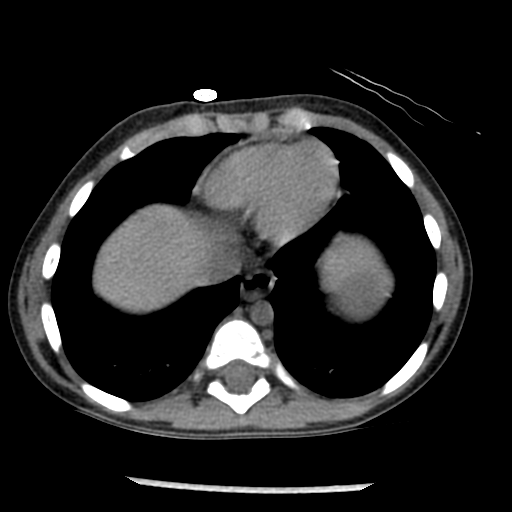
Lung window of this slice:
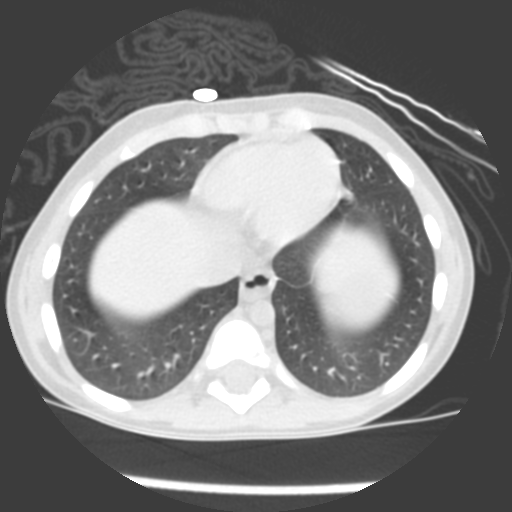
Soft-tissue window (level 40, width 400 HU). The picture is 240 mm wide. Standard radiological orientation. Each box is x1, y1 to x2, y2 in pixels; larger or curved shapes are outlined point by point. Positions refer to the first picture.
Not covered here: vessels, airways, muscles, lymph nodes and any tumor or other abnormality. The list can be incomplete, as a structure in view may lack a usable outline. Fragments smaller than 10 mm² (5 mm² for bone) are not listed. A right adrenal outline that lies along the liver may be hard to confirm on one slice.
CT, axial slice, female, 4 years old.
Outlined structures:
The spinal canal is at outline [236, 361, 241, 361, 250, 365, 255, 373, 255, 380, 252, 386, 245, 392, 240, 392, 232, 389, 226, 382, 225, 373, 229, 366]. The right lung is at outline [209, 134, 235, 134, 238, 139, 219, 150, 204, 165, 184, 201, 150, 201, 133, 208, 115, 224, 93, 254, 89, 288, 93, 297, 108, 309, 127, 318, 140, 319, 166, 310, 199, 288, 216, 286, 237, 277, 237, 304, 213, 328, 201, 356, 180, 382, 150, 399, 125, 399, 86, 380, 66, 354, 52, 304, 52, 283, 60, 262, 62, 243, 74, 217, 114, 167, 163, 140, 200, 138]. The left lung is at outline [314, 128, 332, 128, 350, 134, 366, 142, 382, 157, 415, 200, 435, 256, 431, 315, 421, 340, 384, 383, 351, 397, 330, 397, 301, 383, 286, 368, 274, 343, 274, 308, 270, 295, 278, 278, 270, 264, 272, 259, 287, 244, 312, 232, 341, 198, 351, 195, 340, 179, 339, 159, 312, 132] with a hole [341, 226, 370, 234, 384, 248, 396, 271, 398, 284, 394, 297, 375, 320, 363, 327, 346, 327, 332, 322, 325, 314, 312, 277, 315, 256, 330, 234]. Heart: outline [301, 135, 310, 135, 321, 141, 335, 156, 339, 169, 333, 200, 308, 230, 281, 245, 271, 245, 205, 202, 202, 190, 206, 177, 224, 155, 244, 144, 287, 142]. Esophagus at outline [256, 267, 263, 267, 270, 270, 274, 276, 274, 284, 271, 291, 268, 294, 255, 300, 247, 301, 244, 300, 241, 296, 241, 281, 246, 272]. Liver at outline [150, 204, 190, 208, 232, 224, 243, 241, 243, 260, 238, 273, 224, 281, 196, 285, 146, 313, 125, 311, 99, 295, 94, 289, 93, 274, 101, 245, 127, 217]; outline [341, 232, 360, 234, 372, 241, 393, 278, 393, 287, 389, 287, 381, 281, 371, 269, 357, 267, 347, 272, 331, 292, 328, 293, 322, 289, 319, 270, 320, 259, 332, 239]. The stomach is at outline [357, 269, 369, 270, 390, 291, 388, 299, 375, 316, 368, 321, 360, 323, 344, 319, 332, 310, 327, 301, 327, 297, 338, 289, 348, 274]. Skeleton at outline [45, 304, 48, 305, 53, 311, 59, 333, 60, 342, 56, 350, 52, 347, 48, 339, 42, 321, 41, 312, 42, 307]; x1=42 y1=245 x2=59 y2=277; x1=69 y1=182 x2=91 y2=215; outline [84, 385, 91, 386, 107, 394, 124, 400, 128, 404, 129, 408, 123, 411, 117, 411, 106, 407, 91, 398, 84, 391]; x1=121 y1=148 x2=133 y2=158; outline [234, 320, 246, 323, 255, 331, 263, 348, 263, 353, 268, 358, 267, 365, 261, 366, 241, 358, 234, 358, 217, 367, 212, 368, 208, 366, 207, 359, 211, 352, 216, 334, 225, 324]; outline [262, 378, 268, 384, 268, 392, 254, 402, 243, 413, 238, 413, 227, 403, 208, 391, 208, 388, 212, 382, 218, 382, 229, 394, 247, 395, 252, 390, 252, 387, 255, 383]; x1=277 y1=366 x2=293 y2=385; outline [423, 344, 426, 345, 426, 351, 417, 369, 401, 385, 385, 393, 384, 390, 386, 384, 405, 365, 417, 349]; x1=388 y1=153 x2=413 y2=186; x1=424 y1=215 x2=440 y2=247; x1=433 y1=273 x2=447 y2=308. The outer skin contour is at outline [280, 94, 331, 96, 368, 110, 409, 147, 447, 197, 467, 241, 472, 277, 463, 324, 441, 366, 414, 393, 378, 417, 348, 431, 311, 437, 163, 437, 111, 425, 71, 407, 32, 372, 16, 342, 8, 315, 8, 288, 16, 258, 26, 235, 54, 191, 72, 167, 113, 126, 135, 112, 170, 102, 203, 105].